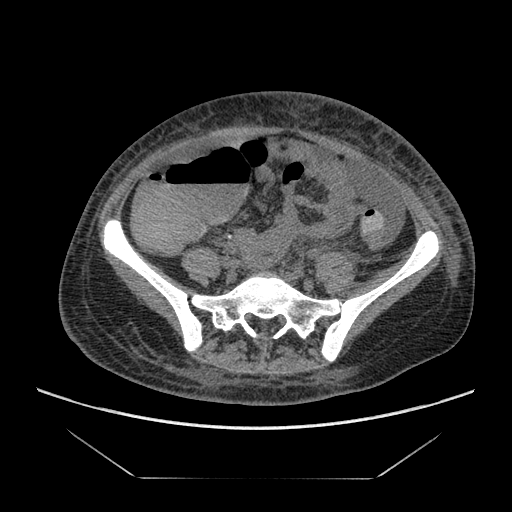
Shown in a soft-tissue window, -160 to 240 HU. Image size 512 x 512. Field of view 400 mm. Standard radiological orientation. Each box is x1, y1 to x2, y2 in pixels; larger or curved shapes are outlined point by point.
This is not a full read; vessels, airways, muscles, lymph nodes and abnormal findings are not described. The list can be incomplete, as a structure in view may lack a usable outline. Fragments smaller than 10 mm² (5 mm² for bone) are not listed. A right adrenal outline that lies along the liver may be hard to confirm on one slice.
Transverse CT slice, 15 y, female.
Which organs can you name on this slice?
Small intestine and large intestine.
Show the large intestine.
Outline [249, 137, 257, 137, 269, 145, 269, 159, 253, 169, 245, 201, 226, 223, 210, 226, 184, 251, 172, 257, 150, 255, 133, 242, 128, 227, 130, 208, 134, 190, 146, 173]; outline [368, 207, 377, 209, 383, 217, 383, 226, 375, 234, 363, 233, 360, 230, 360, 216, 362, 212]; about 65.2 cm² on this slice.
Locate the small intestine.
Outline [268, 137, 302, 140, 342, 155, 346, 160, 358, 214, 347, 233, 331, 238, 296, 235, 277, 265, 253, 268, 244, 265, 244, 253, 238, 247, 221, 245, 220, 239, 239, 227, 263, 232, 271, 227, 283, 210, 279, 175, 285, 163, 272, 161]; about 54.2 cm² on this slice.
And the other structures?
- Skeleton: outline [111, 220, 119, 223, 127, 242, 145, 264, 167, 282, 186, 294, 189, 309, 201, 326, 201, 341, 194, 349, 189, 350, 186, 348, 180, 321, 167, 298, 141, 274, 105, 247, 104, 228]; outline [426, 232, 434, 233, 437, 238, 434, 256, 382, 292, 356, 316, 332, 360, 324, 356, 322, 347, 329, 327, 341, 317, 339, 312, 318, 317, 312, 330, 304, 337, 291, 327, 276, 337, 286, 323, 282, 314, 262, 317, 247, 312, 244, 319, 255, 333, 251, 335, 240, 323, 226, 330, 216, 327, 213, 314, 192, 302, 196, 295, 222, 296, 247, 280, 259, 277, 277, 278, 314, 300, 343, 303, 391, 278, 409, 259, 418, 240]
- Outer skin contour: outline [273, 90, 326, 96, 374, 116, 409, 142, 436, 172, 459, 206, 473, 245, 473, 304, 463, 334, 445, 352, 381, 385, 295, 405, 242, 405, 188, 399, 144, 387, 99, 366, 66, 332, 58, 304, 64, 261, 98, 182, 130, 145, 172, 116, 216, 98]